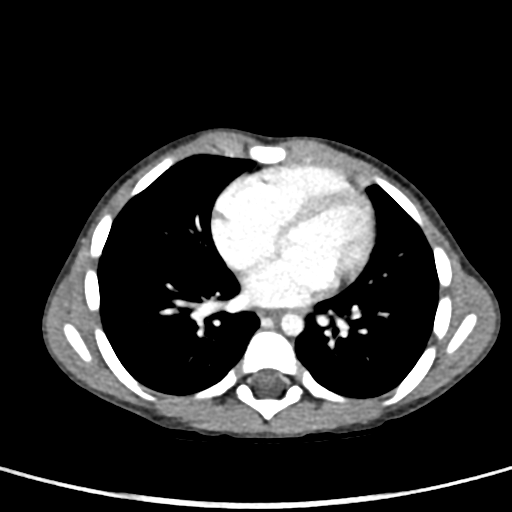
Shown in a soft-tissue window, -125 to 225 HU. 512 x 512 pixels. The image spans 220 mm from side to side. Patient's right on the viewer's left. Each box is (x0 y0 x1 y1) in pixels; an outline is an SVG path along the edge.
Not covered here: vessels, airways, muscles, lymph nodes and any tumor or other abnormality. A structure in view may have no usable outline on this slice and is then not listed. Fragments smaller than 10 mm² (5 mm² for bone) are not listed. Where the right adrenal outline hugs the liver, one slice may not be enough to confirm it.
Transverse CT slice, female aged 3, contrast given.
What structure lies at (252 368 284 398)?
Spinal canal.
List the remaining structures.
- Right lung: outline M197 156L251 163L217 190L209 210L211 243L231 273L237 290L230 297L216 289L207 296L199 293L197 299H187L179 284L162 281L163 288L172 295L165 298L168 304L158 309L150 319H137L136 324H143L137 335L164 318L183 316L194 324L193 333L197 339L182 366L185 368L201 349L203 340L219 350L218 339L207 333L211 327L225 325L219 315L246 318L251 314L257 319V326L239 358L214 383L196 391L172 393L147 385L120 360L102 320L98 271L110 231L120 213L165 172Z with a hole M196 211L200 212L205 229L202 239L208 243L206 248H197L196 240L185 228L193 226Z
- Left lung: outline M373 186L380 188L423 235L433 257L437 298L429 334L411 368L387 390L362 397L339 393L323 385L301 361L296 342L312 322L326 339V347L339 361L336 345L340 339L370 333L367 325L355 324L365 316L360 304L352 303L340 312L333 307L318 310V305L349 289L372 261L379 243L378 214L369 193Z with a hole M378 309L391 311V320L372 318L371 314Z
- Heart: outline M290 162H314L328 166L343 174L363 193L373 212V246L362 270L341 291L298 307L253 306L244 297L240 282L214 243L212 211L222 191L241 174L263 166Z
- Esophagus: (260 309 285 323)
- Skeleton: (65 326 88 358); (85 273 99 307); (91 218 110 254); outline M99 332L102 333L107 339L117 359L137 384L140 390L139 392L132 390L123 383L110 368L98 346L96 336Z; (136 161 168 190); (202 374 234 396); outline M242 386L246 387L252 395L259 400L281 399L293 387L298 388L300 390V393L298 398L294 402L280 409L273 415L266 417L240 398L238 395V389Z; (244 332 295 373); (252 146 284 163); (304 375 337 400); outline M383 181L396 188L409 200L417 211V218L413 217L390 195L382 186L381 182Z; outline M428 350H431L434 355L427 372L415 387L404 396L396 399L395 396L400 385L422 355Z; (434 250 451 283); (434 300 451 335); (449 317 474 349)
- Outer skin contour: outline M212 128H233L277 137L313 136L333 140L369 154L410 182L439 215L495 297L499 329L487 354L452 387L416 411L361 431L289 439L214 437L170 429L113 405L75 383L52 358L44 341L42 318L50 291L76 239L96 205L125 172L163 146Z